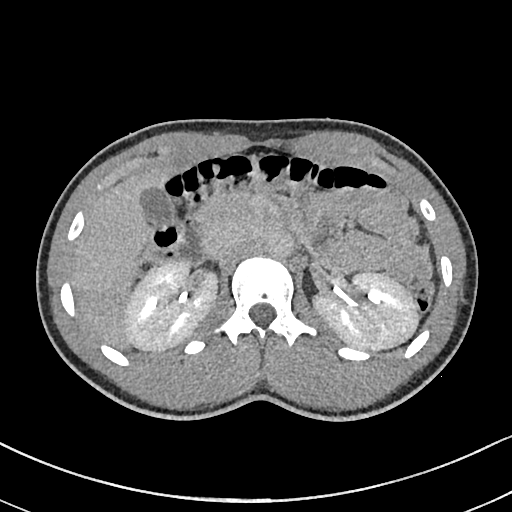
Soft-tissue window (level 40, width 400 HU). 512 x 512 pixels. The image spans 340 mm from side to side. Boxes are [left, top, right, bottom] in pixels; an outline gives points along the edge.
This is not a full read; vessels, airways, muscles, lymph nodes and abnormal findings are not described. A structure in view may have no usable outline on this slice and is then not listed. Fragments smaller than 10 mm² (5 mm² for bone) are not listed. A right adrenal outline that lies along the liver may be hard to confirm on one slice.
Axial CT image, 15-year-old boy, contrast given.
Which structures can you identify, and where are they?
The liver is at outline 168,167 179,168 160,185 144,185 136,193 136,204 149,228 149,235 137,254 122,312 123,330 130,348 120,350 90,335 80,323 71,281 74,249 88,211 99,197 126,180. Right kidney at outline 175,261 187,261 191,265 176,301 180,304 188,300 197,289 203,272 209,270 215,274 217,282 213,304 198,326 181,343 160,351 138,349 131,344 125,330 128,298 149,271. The large intestine is at outline 178,220 181,222 182,228 180,240 174,249 175,258 157,263 140,277 134,278 133,275 138,259 141,252 147,246 150,240 152,228 157,225 170,225; outline 242,153 299,156 322,166 356,166 384,177 387,187 382,190 369,186 358,189 343,187 326,191 308,180 296,184 283,175 266,182 261,172 255,171 247,182 223,187 195,207 184,210 174,203 163,186 174,174 202,159; [410, 280, 433, 316]. Gallbladder at [138, 187, 174, 223]. The duodenum is at [177, 217, 206, 264]. The pancreas is at [198, 193, 264, 237]. The small intestine is at outline 256,172 266,184 282,177 297,186 308,182 326,193 343,189 385,191 390,186 397,188 408,200 407,213 417,218 420,229 417,242 429,245 431,277 417,279 406,286 382,271 342,272 326,268 292,233 265,228 264,208 254,197 243,192. Spinal canal: [250, 304, 275, 325]. Left kidney at outline 361,273 387,275 402,285 411,296 417,313 417,325 413,334 404,342 383,350 357,349 340,340 319,315 314,296 321,292 332,293 354,308 380,304 381,299 376,294 370,291 363,293 355,288 352,278. Bones: [60, 283, 74, 315]; [68, 212, 83, 240]; outline 103,345 106,345 118,351 125,357 128,361 128,364 117,364 105,356 101,350 101,347; [185, 341, 204, 354]; outline 254,257 269,258 279,262 287,270 293,286 291,312 296,319 312,327 316,331 314,335 302,332 290,345 284,335 276,333 269,327 277,313 266,301 256,302 248,310 253,323 264,331 263,337 256,328 252,328 247,333 239,333 236,342 233,343 223,329 216,331 230,318 236,308 232,292 232,280 236,269 245,260; [338, 347, 369, 360]; outline 426,330 429,333 429,335 425,343 413,355 408,358 406,357 405,353 408,346 422,332; [420, 199, 435, 220]; [441, 256, 452, 286]. Skin surface: outline 196,118 333,118 359,122 397,138 429,165 457,203 471,231 477,255 477,290 471,319 460,345 425,386 386,411 349,421 315,419 264,401 248,403 210,417 177,420 153,417 117,403 65,362 46,333 36,295 40,242 58,198 75,174 112,142 153,124.